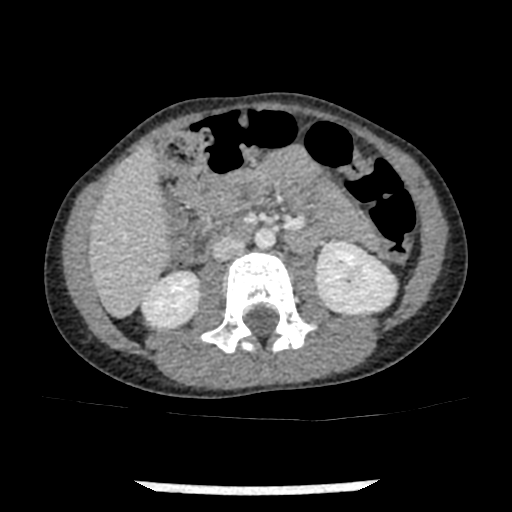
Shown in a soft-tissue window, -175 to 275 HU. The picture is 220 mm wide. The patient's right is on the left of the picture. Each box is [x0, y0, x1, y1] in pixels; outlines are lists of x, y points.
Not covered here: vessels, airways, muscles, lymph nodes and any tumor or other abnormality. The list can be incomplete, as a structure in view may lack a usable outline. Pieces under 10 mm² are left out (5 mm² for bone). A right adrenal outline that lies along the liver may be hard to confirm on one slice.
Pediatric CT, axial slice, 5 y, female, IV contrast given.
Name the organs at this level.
Liver, duodenum, small intestine, large intestine, right kidney and left kidney.
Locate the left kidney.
Outline 334,240 361,248 391,271 397,282 397,291 385,308 374,313 354,315 333,311 324,304 316,284 316,266 323,246.
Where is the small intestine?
Outline 292,144 300,146 310,161 339,177 343,189 360,207 378,240 379,246 375,251 347,239 329,237 307,256 294,253 287,246 284,233 302,230 308,220 303,214 293,214 280,193 268,208 197,226 198,213 184,198 181,192 183,184 201,174 224,176 237,172 263,154.
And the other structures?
- Liver: outline 146,145 151,147 157,170 168,261 135,309 117,317 106,309 94,286 88,254 90,231 99,202 115,170 127,156
- Duodenum: outline 229,218 236,218 254,227 254,237 252,242 248,242 235,234 219,237 211,246 208,259 203,263 196,263 192,257 192,240 194,235 200,229 209,224
- Large intestine: outline 244,107 282,109 291,113 297,122 297,135 288,145 266,151 240,169 224,174 202,171 179,186 182,199 196,218 190,239 190,263 183,268 166,271 171,247 155,148 163,136 174,130 218,112; outline 319,120 342,125 354,137 359,153 368,162 383,158 402,178 417,216 415,240 403,263 390,264 377,254 382,245 365,210 348,193 337,172 317,163 306,152 303,145 306,131
- Right kidney: outline 180,271 193,272 199,279 201,297 196,312 187,322 175,329 155,330 148,327 144,323 141,313 141,304 144,297 160,280
- Bones: outline 253,252 275,256 287,271 297,314 306,324 314,326 305,334 300,347 293,348 289,344 287,348 273,350 274,343 281,336 276,331 280,315 275,307 262,301 253,303 243,313 242,321 250,334 240,338 232,352 226,352 215,343 201,338 204,333 220,326 224,320 229,267 237,258
- Skin surface: outline 274,94 305,95 332,104 402,138 428,159 455,202 465,234 466,274 453,308 438,328 402,359 371,375 338,384 222,399 192,399 145,391 100,371 80,356 62,336 46,298 46,247 67,193 124,136 164,108 195,99 235,99